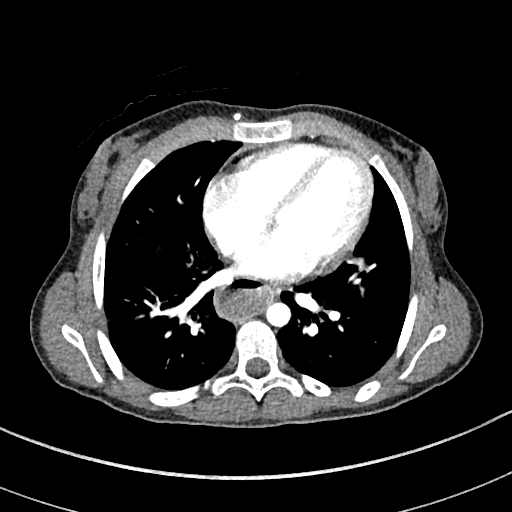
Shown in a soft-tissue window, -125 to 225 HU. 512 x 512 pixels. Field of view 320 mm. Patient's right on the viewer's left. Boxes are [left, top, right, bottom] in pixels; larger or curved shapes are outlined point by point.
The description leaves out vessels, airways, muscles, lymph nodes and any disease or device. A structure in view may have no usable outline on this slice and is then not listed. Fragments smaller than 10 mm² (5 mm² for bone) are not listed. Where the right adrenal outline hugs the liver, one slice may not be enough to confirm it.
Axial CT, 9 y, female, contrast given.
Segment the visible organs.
The right breast is at outline 141,129 149,129 151,131 144,135 140,139 137,148 121,160 111,171 94,218 86,226 82,225 78,219 77,204 96,152 106,140 131,134; about 9.4 cm² on this slice. The right lung is at outline 199,142 238,144 207,182 201,198 201,227 218,264 214,261 201,267 197,261 205,256 200,256 186,241 187,256 183,265 187,272 195,269 197,275 191,277 195,283 191,291 178,303 169,305 171,302 167,298 161,299 151,287 143,284 141,286 153,297 151,301 146,297 141,299 147,307 145,311 135,309 137,301 128,297 122,299 132,304 131,309 137,312 131,318 135,326 144,319 153,322 161,316 169,322 174,318 178,326 187,325 194,338 200,334 207,336 204,323 215,316 233,325 233,346 227,360 210,377 192,385 175,387 172,382 169,387 161,387 139,377 127,367 112,344 109,324 116,318 106,311 106,249 122,207 140,181 173,152 with a hole 200,174 202,178 192,190 191,187 with a hole 178,192 186,202 183,206 172,198 with a hole 146,203 155,210 154,215 147,210 with a hole 160,234 168,238 168,243 164,256 155,258 145,246 152,244 with a hole 167,329 172,334 165,340 163,334; [196, 302, 204, 315]; about 74.0 cm² on this slice. Heart: outline 292,142 334,146 358,155 369,169 372,196 363,230 341,264 316,277 281,283 244,273 224,261 207,232 203,208 209,184 223,170 260,149; about 73.7 cm² on this slice. Esophagus at [214, 277, 274, 320]; about 7.8 cm² on this slice. Spinal canal at [246, 358, 268, 376]. The left lung is at outline 376,173 395,201 409,260 409,288 403,322 393,350 370,375 345,385 326,383 299,371 284,356 278,333 292,321 294,313 282,295 290,293 293,301 310,313 307,323 295,318 303,336 313,338 320,332 319,326 329,321 344,332 340,319 344,316 348,320 350,317 335,309 332,303 326,308 323,297 319,302 311,291 300,288 347,264 352,270 345,283 349,288 356,286 360,297 365,297 363,276 378,263 370,262 355,250 370,223; about 50.8 cm² on this slice. Left breast: outline 391,140 395,140 403,148 408,150 418,150 422,148 429,154 433,161 437,179 438,198 441,206 441,220 439,226 434,231 428,232 422,226 417,211 418,191 411,164 404,154 392,146 390,143; about 7.7 cm² on this slice. Skeleton at outline 64,325 75,330 82,337 89,360 102,380 100,382 95,378 81,350 64,337 62,333 62,327; [92, 235, 105, 307]; outline 99,331 107,338 119,360 122,375 120,379 112,371 102,353 97,335; outline 144,159 149,160 153,164 153,166 124,196 124,191 129,181; [150, 387, 197, 406]; outline 251,321 261,322 272,332 275,339 277,367 281,372 294,379 301,387 302,392 299,396 294,395 288,388 283,386 271,387 258,400 251,392 238,385 228,387 218,394 214,393 212,386 216,380 236,372 240,357 237,346 238,333 244,324 with a hole 257,355 267,360 271,368 267,376 257,380 249,377 244,371 246,362; [234, 120, 291, 143]; [303, 376, 330, 396]; outline 372,381 376,381 379,384 378,389 372,396 366,400 357,401 355,398 359,390 364,385; outline 375,155 377,155 383,163 388,173 399,188 405,201 412,230 411,248 408,244 404,224 396,199 384,177 369,161; outline 414,297 417,299 414,323 407,343 403,351 398,356 397,348 400,335 406,319 408,307 411,300; outline 441,324 445,327 445,333 443,336 440,339 429,343 417,357 410,372 405,377 401,378 400,376 408,368 413,357 424,344 430,332 433,328. The outer skin contour is at outline 194,99 261,108 297,104 336,106 377,120 426,150 445,191 445,252 473,294 482,315 479,344 459,373 428,393 376,415 263,429 144,421 80,395 62,386 49,374 32,344 30,315 41,285 66,246 72,197 82,172 100,144 120,128.